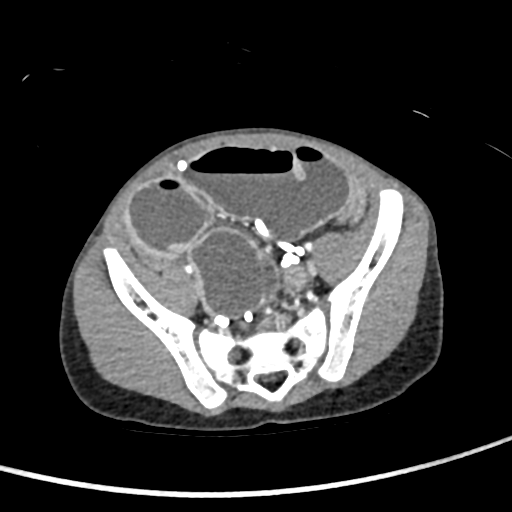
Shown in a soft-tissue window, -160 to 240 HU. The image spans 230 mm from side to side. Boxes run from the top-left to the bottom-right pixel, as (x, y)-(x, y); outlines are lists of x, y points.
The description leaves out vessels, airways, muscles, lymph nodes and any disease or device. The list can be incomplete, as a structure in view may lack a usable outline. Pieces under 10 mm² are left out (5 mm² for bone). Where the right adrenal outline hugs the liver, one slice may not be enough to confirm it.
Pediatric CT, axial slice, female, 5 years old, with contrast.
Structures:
- Small intestine: outline (226, 144) (276, 148) (308, 145) (341, 162) (351, 174) (349, 197) (336, 215) (296, 239) (277, 240) (271, 244) (270, 254) (278, 278) (277, 291) (265, 304) (238, 317) (206, 312) (195, 272) (183, 255) (160, 269) (147, 267) (134, 248) (125, 222) (126, 205) (136, 188) (209, 148); about 49.7 cm² on this slice
- Large intestine: (282, 265)-(307, 292); outline (354, 177) (361, 182) (364, 188) (365, 204) (361, 215) (352, 226) (347, 222) (337, 223) (336, 220) (348, 204) (353, 190); about 2.7 cm² on this slice
- Rectum: (242, 324)-(258, 333)
- Skeleton: outline (384, 190) (394, 190) (401, 197) (399, 233) (389, 257) (367, 292) (351, 354) (342, 376) (335, 381) (324, 378) (319, 372) (326, 358) (326, 348) (305, 376) (278, 400) (269, 400) (218, 379) (216, 383) (225, 397) (218, 405) (207, 407) (189, 389) (177, 362) (163, 342) (124, 305) (112, 284) (104, 254) (108, 248) (119, 254) (134, 277) (157, 302) (192, 323) (192, 339) (197, 349) (203, 331) (222, 333) (234, 341) (227, 361) (232, 366) (247, 364) (253, 353) (243, 342) (249, 338) (263, 333) (286, 332) (315, 309) (320, 310) (327, 321) (329, 319) (330, 295) (360, 263) (376, 227) (380, 194) with a hole (290, 336) (298, 337) (306, 346) (299, 359) (296, 355) (288, 357) (282, 350) with a hole (280, 369) (288, 375) (274, 392) (266, 390) (253, 379) (258, 373)
- Outer skin contour: outline (245, 128) (281, 129) (337, 144) (393, 175) (421, 198) (433, 219) (443, 286) (443, 336) (435, 363) (407, 390) (381, 405) (316, 421) (237, 431) (192, 431) (153, 427) (96, 412) (74, 391) (60, 354) (62, 299) (80, 250) (119, 189) (154, 156) (188, 138)